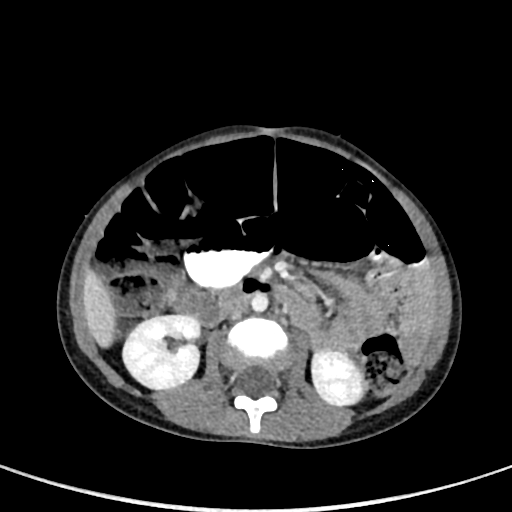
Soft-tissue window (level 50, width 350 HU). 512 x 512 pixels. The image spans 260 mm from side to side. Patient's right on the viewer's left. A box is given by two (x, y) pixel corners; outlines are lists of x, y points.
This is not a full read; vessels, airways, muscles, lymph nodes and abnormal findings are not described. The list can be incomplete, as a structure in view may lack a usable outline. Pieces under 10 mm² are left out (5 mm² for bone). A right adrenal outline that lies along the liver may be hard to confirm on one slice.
Transverse CT slice, 6-year-old female, with contrast.
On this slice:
- Liver: (84, 271)-(113, 347); area 4.1 cm²
- Duodenum: outline (244, 276) (264, 280) (271, 284) (273, 288) (268, 293) (258, 292) (251, 295) (230, 295) (224, 302) (224, 316) (222, 320) (212, 327) (205, 326) (193, 315) (177, 313) (171, 308) (172, 294) (180, 286) (207, 288) (232, 287) (237, 285); area 6.2 cm²
- Small bowel: outline (355, 161) (373, 171) (397, 196) (417, 228) (431, 262) (437, 287) (437, 307) (427, 347) (415, 367) (397, 331) (399, 310) (396, 307) (384, 327) (363, 337) (354, 351) (331, 347) (312, 349) (309, 334) (291, 323) (287, 305) (275, 296) (276, 284) (287, 287) (309, 304) (316, 304) (321, 324) (326, 329) (338, 314) (342, 298) (332, 286) (292, 258) (267, 265) (258, 273) (246, 273) (232, 285) (217, 286) (194, 283) (184, 265) (185, 251) (215, 231) (226, 219) (269, 218) (275, 214) (318, 208) (335, 200) (348, 186); area 63.1 cm²
- Large bowel: outline (257, 134) (285, 136) (344, 155) (351, 167) (344, 188) (332, 199) (314, 207) (240, 218) (222, 214) (216, 228) (182, 251) (185, 278) (171, 292) (166, 307) (116, 339) (114, 311) (94, 269) (92, 252) (117, 205) (138, 179) (164, 158) (174, 154) (182, 157) (191, 148); outline (381, 331) (393, 332) (398, 337) (409, 360) (411, 372) (407, 380) (399, 388) (383, 397) (374, 397) (368, 394) (366, 390) (359, 344) (367, 336); area 67.4 cm²
- Right kidney: outline (162, 315) (183, 315) (199, 322) (198, 337) (176, 339) (165, 335) (162, 338) (172, 353) (184, 344) (195, 345) (199, 350) (199, 360) (193, 375) (184, 383) (154, 389) (140, 383) (128, 371) (123, 361) (123, 346) (137, 325); area 11.5 cm²
- Left kidney: (311, 350)-(364, 406); area 6.2 cm²
- Bone: (229, 318)-(286, 357); outline (238, 396) (246, 396) (252, 400) (270, 397) (274, 400) (274, 409) (266, 411) (261, 415) (259, 421) (259, 428) (257, 431) (253, 431) (250, 428) (250, 419) (247, 412) (244, 409) (237, 407) (235, 405) (234, 402)
- Body surface (skin): outline (226, 126) (262, 130) (307, 127) (333, 134) (360, 150) (401, 183) (423, 205) (439, 228) (451, 252) (459, 280) (459, 342) (451, 367) (436, 393) (415, 414) (395, 427) (359, 443) (318, 450) (192, 439) (156, 429) (116, 410) (87, 386) (70, 363) (58, 330) (56, 297) (66, 252) (84, 217) (109, 188) (134, 169) (189, 138)